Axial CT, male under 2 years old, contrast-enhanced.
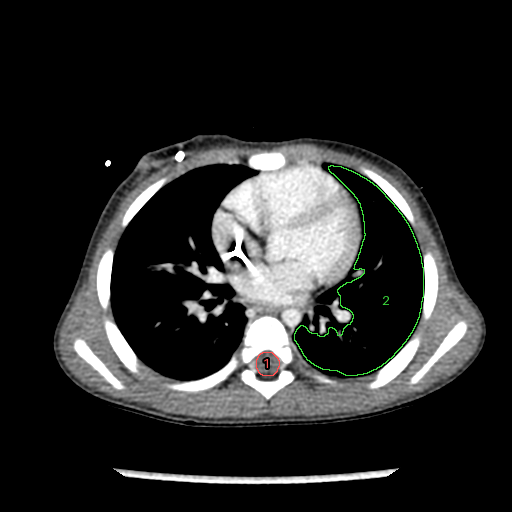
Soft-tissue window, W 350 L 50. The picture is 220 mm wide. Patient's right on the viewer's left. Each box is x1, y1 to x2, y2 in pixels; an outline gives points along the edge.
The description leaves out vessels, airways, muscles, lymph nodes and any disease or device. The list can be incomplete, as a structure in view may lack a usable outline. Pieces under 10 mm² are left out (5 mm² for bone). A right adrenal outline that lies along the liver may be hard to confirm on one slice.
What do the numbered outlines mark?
1: vertebral canal
2: left lung
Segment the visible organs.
- Vertebral canal: x1=256 y1=352 x2=279 y2=375
- Right lung: outline [213, 165, 243, 166, 252, 173, 225, 194, 211, 218, 211, 242, 221, 268, 208, 263, 202, 267, 195, 259, 192, 260, 186, 269, 207, 286, 197, 298, 185, 299, 181, 304, 186, 315, 194, 317, 202, 325, 211, 318, 219, 317, 229, 306, 239, 306, 244, 318, 242, 334, 227, 361, 219, 368, 202, 375, 174, 377, 145, 362, 122, 333, 112, 307, 114, 257, 127, 227, 153, 196, 188, 172]; x1=209 y1=285 x2=231 y2=296
- Left lung: outline [330, 165, 359, 174, 385, 194, 408, 223, 423, 267, 423, 297, 412, 332, 385, 363, 357, 375, 345, 375, 314, 365, 294, 340, 294, 333, 300, 325, 320, 336, 326, 334, 329, 327, 340, 335, 353, 315, 340, 305, 337, 289, 364, 272, 353, 268, 365, 234, 360, 204, 329, 171]
- Heart: outline [296, 167, 321, 169, 349, 193, 357, 208, 360, 240, 351, 266, 333, 285, 300, 301, 275, 303, 243, 293, 233, 286, 214, 243, 212, 222, 225, 197, 239, 184, 257, 175]
- Esophagus: x1=256 y1=302 x2=279 y2=314
- Bone: outline [77, 340, 82, 340, 85, 343, 91, 352, 120, 383, 122, 386, 120, 388, 115, 387, 76, 351, 74, 345]; x1=97 y1=251 x2=112 y2=307; outline [106, 322, 110, 322, 116, 327, 133, 352, 135, 356, 135, 371, 131, 370, 125, 365, 112, 347, 106, 332]; outline [160, 180, 163, 180, 162, 184, 133, 216, 124, 224, 123, 218, 132, 203, 146, 189]; outline [233, 359, 235, 361, 235, 366, 232, 370, 223, 379, 208, 388, 196, 391, 189, 391, 176, 389, 173, 387, 175, 385, 195, 382, 207, 378, 222, 370]; x1=242 y1=316 x2=291 y2=363; outline [246, 370, 251, 370, 255, 378, 261, 382, 276, 381, 279, 378, 282, 371, 289, 372, 293, 378, 289, 383, 267, 398, 242, 379, 242, 373]; x1=250 y1=153 x2=284 y2=170; outline [365, 170, 371, 171, 384, 179, 399, 193, 404, 199, 411, 212, 412, 220, 410, 220, 404, 214, 383, 189, 365, 172]; outline [415, 339, 418, 340, 417, 348, 405, 367, 395, 377, 385, 384, 377, 387, 371, 387, 371, 384, 377, 379, 380, 371, 403, 348]; outline [460, 322, 463, 322, 466, 326, 463, 335, 448, 350, 441, 355, 416, 382, 413, 383, 412, 378, 436, 352, 450, 331]; x1=424 y1=254 x2=438 y2=317
- Body surface (skin): outline [210, 134, 247, 140, 330, 140, 377, 154, 401, 169, 431, 208, 457, 275, 483, 320, 483, 341, 467, 368, 440, 389, 380, 415, 332, 423, 257, 427, 212, 427, 153, 419, 105, 404, 74, 383, 56, 356, 55, 332, 107, 202, 137, 163, 149, 153]